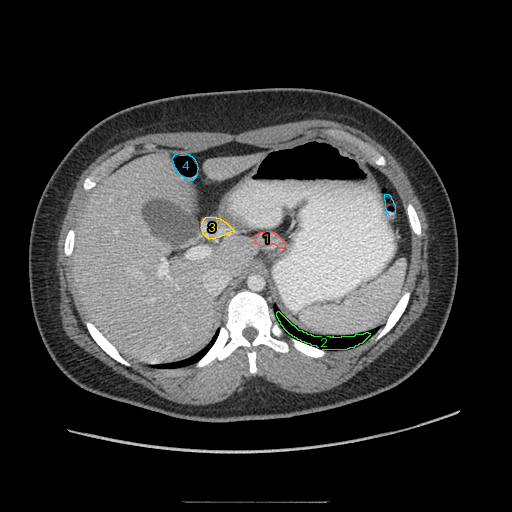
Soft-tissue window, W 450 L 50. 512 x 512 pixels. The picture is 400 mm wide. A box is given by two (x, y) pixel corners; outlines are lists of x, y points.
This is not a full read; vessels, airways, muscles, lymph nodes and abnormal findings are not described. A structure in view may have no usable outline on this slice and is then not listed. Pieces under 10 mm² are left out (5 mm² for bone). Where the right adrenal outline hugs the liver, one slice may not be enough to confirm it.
Axial CT image, female, 16 years old, IV and oral contrast given.
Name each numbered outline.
1: pancreas
2: left lung
3: duodenum
4: large intestine
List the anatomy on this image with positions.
The liver is at outline (162, 152) (168, 154) (176, 173) (192, 186) (195, 194) (195, 206) (191, 209) (172, 197) (162, 195) (146, 197) (138, 205) (141, 227) (154, 242) (169, 250) (168, 257) (205, 260) (218, 243) (237, 235) (253, 239) (258, 251) (219, 294) (215, 325) (207, 342) (181, 359) (151, 363) (124, 352) (92, 319) (78, 287) (75, 242) (82, 211) (94, 190) (135, 158); outline (261, 152) (263, 153) (253, 164) (246, 169) (225, 179) (215, 181) (209, 178) (204, 173) (203, 164) (208, 159) (228, 156) (252, 155). Gallbladder at (139, 197)-(198, 248). Large intestine: (172, 153)-(198, 180); (384, 194)-(395, 218). The right lung is at (178, 353)-(201, 364). Duodenum: (200, 217)-(234, 238). The stomach is at outline (313, 139) (334, 145) (355, 158) (370, 173) (394, 233) (396, 250) (379, 274) (346, 295) (335, 301) (312, 303) (291, 313) (280, 297) (271, 268) (291, 244) (298, 208) (287, 209) (281, 222) (273, 227) (250, 229) (240, 227) (228, 218) (224, 202) (230, 190) (265, 154). Spinal canal: (243, 327)-(257, 340). Pancreas at (254, 231)-(286, 248). Left lung at outline (277, 311) (279, 311) (299, 330) (302, 330) (314, 336) (353, 336) (355, 334) (362, 334) (365, 332) (370, 333) (370, 335) (362, 343) (354, 347) (350, 347) (347, 349) (322, 349) (315, 345) (311, 345) (309, 343) (301, 341) (289, 334) (280, 324) (276, 316). Spleen at outline (400, 258) (404, 258) (406, 262) (401, 289) (389, 312) (375, 326) (352, 333) (324, 333) (308, 327) (298, 317) (302, 310) (314, 304) (329, 305) (341, 302) (380, 276). Bones: (64, 230)-(74, 254); (84, 179)-(95, 189); outline (89, 323) (92, 324) (115, 348) (118, 354) (127, 362) (127, 365) (113, 358) (100, 347) (92, 337) (88, 329) (87, 325); outline (245, 291) (257, 294) (265, 301) (271, 322) (269, 335) (273, 339) (285, 343) (287, 351) (276, 351) (262, 343) (252, 344) (259, 331) (253, 325) (247, 323) (241, 331) (241, 335) (249, 343) (249, 346) (239, 345) (223, 359) (216, 357) (206, 365) (200, 366) (200, 361) (215, 343) (221, 329) (224, 328) (230, 334) (226, 326) (229, 303) (232, 298); (248, 352)-(256, 373); (272, 325)-(279, 335); outline (295, 341) (316, 348) (322, 351) (323, 353) (319, 357) (308, 356) (296, 348); (376, 157)-(383, 164); outline (405, 294) (408, 294) (409, 296) (406, 306) (401, 315) (388, 331) (380, 337) (378, 337) (381, 331) (386, 326) (390, 314); outline (410, 205) (415, 210) (420, 223) (419, 233) (416, 233) (413, 230) (409, 220) (407, 210) (408, 206). The skin surface is at outline (259, 88) (309, 88) (360, 100) (389, 117) (427, 157) (447, 193) (457, 234) (455, 291) (435, 347) (411, 375) (385, 391) (334, 409) (281, 419) (227, 423) (180, 419) (98, 395) (76, 384) (48, 352) (36, 324) (30, 295) (30, 235) (36, 209) (50, 178) (71, 148) (91, 128) (117, 112) (173, 96).